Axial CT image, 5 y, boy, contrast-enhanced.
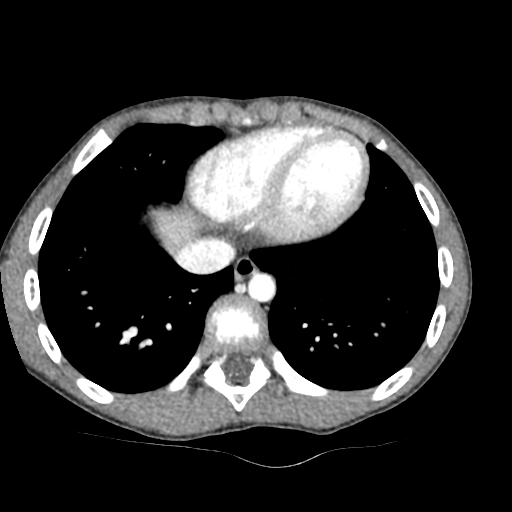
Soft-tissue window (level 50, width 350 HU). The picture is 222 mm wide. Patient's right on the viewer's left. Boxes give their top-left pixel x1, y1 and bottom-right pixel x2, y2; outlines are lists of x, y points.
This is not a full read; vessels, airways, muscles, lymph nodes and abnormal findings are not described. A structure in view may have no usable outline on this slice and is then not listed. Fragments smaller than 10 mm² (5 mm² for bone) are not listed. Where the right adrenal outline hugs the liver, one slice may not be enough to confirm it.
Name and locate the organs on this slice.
The right lung is at outline [137, 124, 211, 126, 221, 131, 221, 138, 199, 153, 186, 168, 178, 199, 148, 202, 138, 211, 136, 222, 180, 268, 190, 274, 205, 276, 231, 267, 233, 286, 218, 295, 207, 308, 197, 347, 175, 376, 154, 389, 125, 393, 107, 389, 89, 379, 65, 357, 44, 315, 38, 260, 52, 215, 71, 181, 125, 130] with a hole [131, 325, 138, 327, 138, 334, 129, 344, 120, 346, 121, 332] with a hole [145, 337, 154, 342, 139, 350, 137, 344]. The liver is at x1=148 y1=204 x2=202 y2=253. The heart is at outline [286, 126, 335, 128, 350, 134, 363, 146, 368, 159, 364, 196, 344, 220, 311, 239, 271, 244, 246, 231, 216, 225, 192, 209, 186, 193, 186, 180, 199, 159, 218, 144, 240, 134]. Spinal canal at x1=223 y1=354 x2=250 y2=382. Esophagus at x1=234 y1=257 x2=255 y2=281. The left lung is at outline [370, 144, 398, 166, 413, 188, 435, 241, 439, 288, 423, 340, 403, 366, 370, 387, 334, 389, 301, 375, 272, 341, 268, 314, 277, 291, 276, 277, 261, 269, 250, 256, 254, 250, 314, 242, 344, 225, 366, 199, 370, 180, 367, 146]. Bones at x1=23 y1=270 x2=39 y2=309; outline [46, 208, 49, 208, 51, 210, 49, 223, 39, 248, 35, 253, 31, 253, 29, 250, 29, 237, 31, 229, 36, 218]; x1=38 y1=324 x2=60 y2=362; outline [101, 129, 111, 141, 83, 167, 74, 173, 73, 167, 78, 155, 87, 143]; x1=77 y1=378 x2=112 y2=403; x1=170 y1=357 x2=199 y2=391; outline [258, 359, 261, 360, 269, 372, 269, 376, 265, 380, 264, 384, 247, 400, 240, 410, 237, 410, 222, 393, 205, 381, 204, 374, 207, 369, 213, 362, 218, 362, 221, 360, 219, 367, 223, 372, 225, 378, 224, 381, 229, 386, 245, 387, 250, 383, 250, 374, 254, 368, 255, 362]; x1=212 y1=308 x2=258 y2=341; outline [276, 352, 279, 352, 287, 364, 300, 376, 324, 389, 326, 392, 323, 395, 314, 396, 298, 393, 291, 390, 283, 376, 276, 370, 274, 366, 273, 356]; outline [404, 368, 411, 368, 411, 374, 406, 382, 387, 397, 377, 400, 374, 399, 373, 395, 376, 389, 384, 381]; x1=377 y1=140 x2=385 y2=148; outline [417, 183, 421, 184, 431, 194, 436, 203, 439, 212, 439, 219, 436, 225, 430, 221, 418, 199, 415, 189, 415, 185]; x1=427 y1=305 x2=445 y2=346; x1=438 y1=248 x2=453 y2=286. The skin surface is at outline [278, 95, 336, 104, 373, 119, 419, 163, 451, 206, 469, 255, 471, 295, 462, 327, 432, 375, 397, 405, 332, 433, 260, 427, 187, 441, 155, 439, 125, 430, 85, 411, 40, 381, 27, 367, 19, 351, 1, 305, 0, 281, 1, 236, 37, 185, 92, 127, 124, 109, 178, 96, 249, 98].